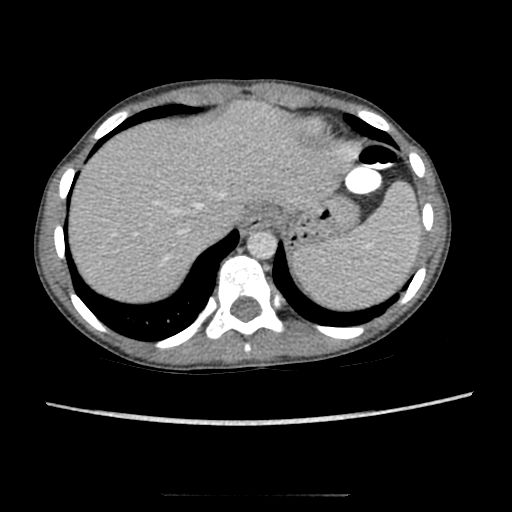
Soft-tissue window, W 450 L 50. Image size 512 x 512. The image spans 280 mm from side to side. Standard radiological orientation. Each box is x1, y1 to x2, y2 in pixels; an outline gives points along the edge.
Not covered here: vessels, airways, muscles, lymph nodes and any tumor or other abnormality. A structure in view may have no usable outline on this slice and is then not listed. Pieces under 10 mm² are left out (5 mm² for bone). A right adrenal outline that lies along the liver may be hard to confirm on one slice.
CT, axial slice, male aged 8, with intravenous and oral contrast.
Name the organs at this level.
Liver, right lung, spinal canal, esophagus, stomach, left lung, spleen, heart and large intestine.
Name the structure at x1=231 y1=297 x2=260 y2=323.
Spinal canal.
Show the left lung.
Outline [280, 247, 283, 250, 285, 264, 292, 282, 307, 299, 317, 306, 331, 312, 350, 313, 367, 310, 380, 304, 388, 304, 382, 313, 362, 323, 351, 325, 321, 325, 307, 319, 288, 302, 274, 282, 272, 270, 276, 252]; outline [347, 114, 350, 114, 360, 119, 366, 124, 378, 130, 381, 130, 389, 136, 392, 142, 387, 143, 385, 141, 380, 141, 367, 135, 363, 135, 353, 129, 344, 118].
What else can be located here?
- Liver: outline [238, 99, 256, 100, 294, 113, 299, 130, 308, 138, 356, 138, 361, 149, 336, 188, 309, 207, 297, 210, 270, 198, 249, 203, 240, 212, 235, 225, 196, 256, 180, 283, 166, 297, 149, 302, 125, 302, 95, 290, 80, 274, 69, 239, 72, 193, 86, 162, 111, 138, 133, 126, 151, 120, 202, 114]
- Right lung: outline [228, 235, 233, 237, 233, 248, 217, 263, 213, 288, 205, 304, 186, 327, 162, 339, 137, 339, 116, 331, 94, 313, 74, 288, 71, 263, 85, 285, 103, 298, 129, 306, 148, 306, 163, 302, 182, 287, 198, 257]; outline [174, 104, 188, 106, 192, 110, 183, 113, 171, 113, 168, 115, 164, 115, 162, 117, 154, 117, 151, 119, 146, 119, 144, 121, 140, 121, 123, 129, 119, 128, 119, 126, 125, 120, 145, 110, 148, 110, 150, 108, 157, 108, 160, 106, 171, 106]
- Esophagus: x1=243 y1=214 x2=265 y2=234
- Stomach: outline [333, 194, 340, 194, 351, 199, 357, 204, 360, 214, 360, 220, 356, 226, 333, 239, 301, 241, 287, 246, 265, 213, 265, 206, 269, 201, 289, 210, 302, 212, 317, 206]
- Spleen: outline [398, 179, 412, 187, 421, 219, 417, 259, 406, 280, 385, 300, 359, 309, 332, 309, 310, 299, 290, 271, 286, 250, 304, 243, 327, 242, 346, 236, 366, 220]
- Heart: x1=296 y1=116 x2=337 y2=140
- Large intestine: outline [370, 144, 381, 144, 386, 146, 396, 152, 399, 155, 399, 159, 392, 165, 376, 171, 380, 178, 380, 183, 375, 189, 357, 193, 349, 188, 346, 183, 346, 179, 363, 149]
- Skeleton: x1=54 y1=226 x2=64 y2=257; x1=59 y1=169 x2=74 y2=197; outline [73, 295, 79, 298, 103, 327, 104, 330, 101, 331, 96, 329, 82, 317, 72, 303, 71, 297]; outline [120, 112, 126, 112, 126, 116, 116, 126, 100, 137, 97, 138, 94, 136, 98, 128, 107, 119]; outline [210, 298, 213, 298, 216, 307, 200, 322, 195, 331, 188, 339, 178, 345, 171, 347, 161, 348, 158, 345, 160, 342, 174, 336, 190, 326, 204, 311]; outline [236, 256, 254, 259, 260, 265, 263, 277, 269, 287, 269, 304, 281, 323, 280, 331, 259, 327, 250, 333, 245, 333, 230, 328, 217, 338, 211, 338, 207, 335, 206, 330, 220, 307, 218, 290, 221, 269, 230, 258] with a hole [240, 294, 254, 297, 262, 308, 262, 313, 248, 322, 239, 320, 229, 312, 232, 302]; x1=320 y1=327 x2=362 y2=339; x1=359 y1=111 x2=388 y2=130; outline [422, 268, 425, 271, 423, 281, 414, 295, 406, 302, 402, 302, 402, 299, 414, 276, 418, 270]; x1=409 y1=153 x2=424 y2=176; x1=422 y1=204 x2=433 y2=230
- Outer skin contour: outline [206, 79, 290, 80, 354, 94, 382, 110, 427, 153, 449, 206, 449, 247, 443, 268, 428, 296, 387, 335, 357, 351, 320, 361, 259, 369, 171, 373, 142, 367, 106, 350, 77, 329, 54, 304, 36, 268, 34, 232, 44, 189, 57, 165, 106, 112, 123, 100, 157, 86]